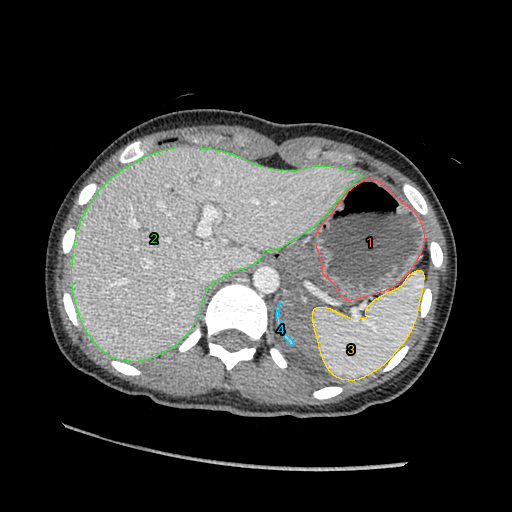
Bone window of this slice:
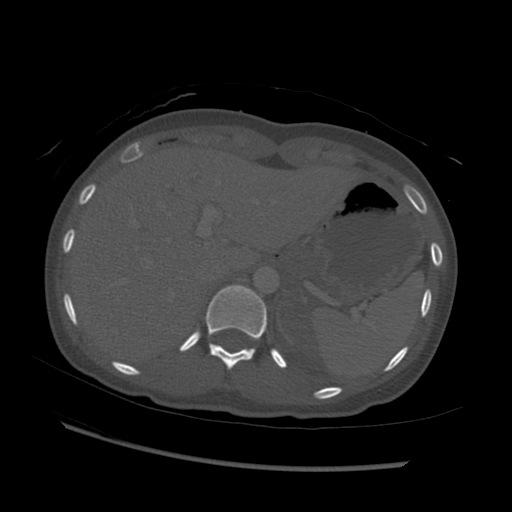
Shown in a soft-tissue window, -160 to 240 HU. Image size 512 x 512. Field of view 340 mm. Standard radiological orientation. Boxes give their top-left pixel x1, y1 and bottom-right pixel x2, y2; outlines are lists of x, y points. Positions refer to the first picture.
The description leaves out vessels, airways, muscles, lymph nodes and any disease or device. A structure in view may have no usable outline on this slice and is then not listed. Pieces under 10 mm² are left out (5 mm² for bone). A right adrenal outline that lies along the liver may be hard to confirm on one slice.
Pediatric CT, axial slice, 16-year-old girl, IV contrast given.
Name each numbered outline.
1: stomach
2: liver
3: spleen
4: left adrenal
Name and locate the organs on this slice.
[{"structure": "vertebral canal", "location": ["outline [227, 328, 234, 328, 244, 333, 246, 337, 246, 342, 244, 346, 237, 350, 229, 350, 219, 343, 218, 333]"]},
{"structure": "liver", "location": ["outline [174, 147, 220, 150, 278, 170, 331, 166, 357, 172, 362, 177, 344, 191, 312, 228, 274, 251, 265, 250, 253, 264, 213, 282, 205, 291, 191, 329, 174, 346, 143, 360, 116, 359, 93, 342, 76, 310, 71, 281, 76, 230, 89, 203, 112, 176, 144, 156]"]},
{"structure": "spleen", "location": ["outline [416, 270, 423, 272, 423, 287, 415, 321, 403, 343, 383, 365, 364, 377, 348, 380, 333, 375, 318, 347, 312, 322, 313, 309, 326, 307, 352, 319, 364, 318, 367, 306, 374, 299, 400, 286]"]},
{"structure": "stomach", "location": ["outline [367, 178, 380, 182, 415, 212, 423, 228, 424, 241, 417, 260, 399, 282, 384, 291, 347, 300, 322, 273, 315, 234, 343, 195]"]},
{"structure": "left adrenal", "location": ["outline [280, 302, 278, 310, 279, 319, 284, 332, 292, 340, 292, 345, 289, 344, 281, 334, 277, 324, 276, 307]"]},
{"structure": "bone", "location": ["outline [71, 228, 75, 232, 72, 247, 68, 252, 64, 252, 62, 246, 63, 238, 67, 231]", "outline [65, 293, 69, 294, 72, 300, 76, 312, 76, 325, 69, 318, 65, 310, 63, 302, 63, 297]", "outline [90, 184, 94, 184, 96, 189, 91, 197, 85, 203, 80, 204, 78, 202, 79, 196, 82, 190]", "outline [113, 361, 119, 361, 133, 366, 139, 371, 139, 373, 136, 375, 124, 374, 118, 371, 112, 365, 111, 363]", "outline [135, 142, 139, 142, 139, 149, 143, 152, 143, 154, 132, 161, 122, 162, 120, 159, 122, 153, 127, 147]", "outline [197, 329, 200, 333, 198, 340, 189, 349, 183, 352, 180, 351, 179, 347]", "outline [232, 285, 243, 286, 251, 290, 260, 297, 266, 307, 266, 328, 257, 339, 252, 338, 235, 327, 208, 334, 205, 316, 209, 303, 222, 288]", "outline [210, 343, 220, 345, 230, 353, 239, 351, 244, 348, 254, 348, 255, 351, 250, 359, 240, 360, 230, 369, 228, 369, 226, 365, 217, 356, 210, 354]", "x1=263 y1=350 x2=265 y2=355", "x1=270 y1=348 x2=286 y2=368", "outline [331, 386, 340, 387, 342, 390, 337, 395, 330, 398, 319, 399, 314, 396, 314, 392, 324, 387]", "outline [404, 346, 408, 347, 405, 355, 395, 366, 387, 371, 384, 371, 384, 368, 388, 364, 388, 362]", "outline [405, 185, 411, 186, 418, 191, 422, 196, 427, 206, 426, 213, 423, 214, 419, 212, 412, 205, 404, 192]", "outline [426, 289, 430, 290, 432, 299, 430, 308, 427, 313, 422, 317, 420, 306, 423, 293]", "outline [432, 242, 435, 242, 442, 251, 443, 257, 442, 262, 439, 266, 434, 265, 431, 260, 430, 245]"]},
{"structure": "body surface (skin)", "location": ["outline [197, 108, 242, 112, 281, 124, 315, 122, 356, 130, 396, 149, 426, 179, 453, 235, 457, 260, 455, 290, 447, 322, 431, 359, 419, 377, 401, 394, 344, 417, 239, 417, 219, 411, 165, 407, 144, 397, 121, 393, 78, 370, 62, 353, 50, 325, 44, 282, 48, 238, 60, 205, 82, 173, 122, 134, 161, 114]"]}]